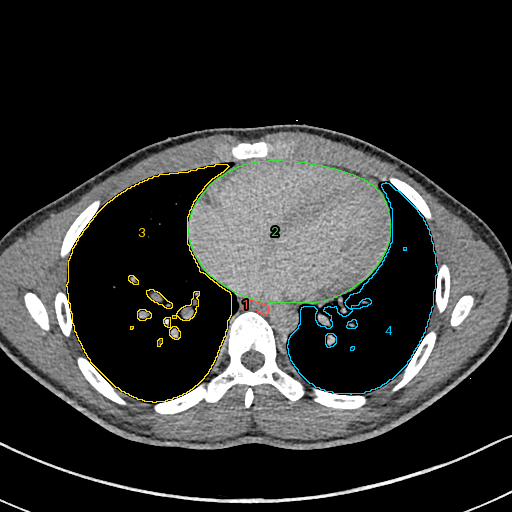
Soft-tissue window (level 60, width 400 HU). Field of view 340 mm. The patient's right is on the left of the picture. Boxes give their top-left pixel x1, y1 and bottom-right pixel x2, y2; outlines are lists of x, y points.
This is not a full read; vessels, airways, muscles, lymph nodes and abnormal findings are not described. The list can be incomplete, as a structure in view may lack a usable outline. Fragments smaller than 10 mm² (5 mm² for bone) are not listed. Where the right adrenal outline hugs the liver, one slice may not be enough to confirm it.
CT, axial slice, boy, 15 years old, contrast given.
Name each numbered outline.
1: esophagus
2: heart
3: right lung
4: left lung
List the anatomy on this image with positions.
- Right lung: outline [215, 164, 229, 166, 213, 178, 193, 202, 187, 217, 187, 243, 199, 270, 231, 294, 231, 315, 225, 336, 208, 373, 192, 389, 165, 401, 137, 399, 115, 387, 90, 362, 78, 340, 68, 302, 68, 260, 78, 237, 96, 213, 127, 188, 159, 174, 187, 172] with a hole [150, 289, 158, 292, 172, 306, 167, 308, 152, 300, 146, 293] with a hole [195, 291, 199, 292, 196, 311, 191, 318, 183, 320, 176, 314, 191, 304] with a hole [140, 309, 148, 311, 151, 316, 140, 320, 137, 317] with a hole [173, 326, 180, 332, 177, 339, 169, 334]; area 116.2 cm²
- Heart: outline [268, 160, 306, 162, 341, 170, 366, 180, 381, 193, 390, 219, 389, 242, 382, 258, 365, 279, 324, 301, 267, 302, 232, 291, 204, 270, 188, 234, 190, 214, 196, 201, 213, 181, 226, 172, 243, 164]; area 102.6 cm²
- Esophagus: outline [243, 299, 248, 299, 267, 305, 269, 308, 268, 313, 266, 315, 263, 315, 254, 309, 243, 309, 240, 305]; area 1.3 cm²
- Vertebral canal: x1=242 y1=352 x2=263 y2=370
- Left lung: outline [385, 182, 417, 209, 429, 229, 437, 266, 433, 306, 419, 344, 407, 364, 392, 379, 364, 393, 325, 391, 309, 383, 298, 372, 288, 354, 288, 339, 300, 323, 303, 306, 314, 306, 317, 323, 327, 328, 332, 322, 331, 316, 323, 311, 324, 307, 336, 306, 340, 314, 347, 315, 352, 310, 345, 305, 345, 300, 358, 292, 382, 263, 392, 241, 392, 209, 381, 187] with a hole [366, 298, 371, 301, 366, 306, 351, 307] with a hole [353, 319, 357, 325, 348, 328, 347, 323] with a hole [328, 333, 336, 337, 336, 342, 329, 347, 325, 343]; area 67.0 cm²
- Bone: outline [27, 293, 34, 294, 45, 308, 48, 317, 48, 329, 46, 330, 42, 328, 29, 312, 24, 299]; x1=55 y1=292 x2=71 y2=335; outline [96, 201, 99, 202, 99, 204, 94, 214, 82, 229, 68, 252, 62, 255, 62, 243, 71, 225, 86, 208]; outline [79, 358, 85, 359, 110, 385, 114, 392, 124, 401, 124, 403, 118, 403, 100, 393, 86, 379, 79, 368]; outline [246, 312, 254, 312, 267, 322, 275, 343, 275, 363, 281, 371, 301, 385, 303, 394, 292, 401, 270, 383, 237, 383, 230, 386, 215, 402, 208, 402, 202, 398, 187, 409, 172, 414, 156, 411, 155, 407, 158, 404, 179, 398, 200, 386, 206, 391, 208, 385, 227, 369, 230, 364, 228, 340, 231, 325, 238, 316] with a hole [251, 347, 265, 357, 263, 366, 253, 373, 240, 363, 240, 356]; x1=232 y1=142 x2=267 y2=159; x1=245 y1=388 x2=253 y2=407; x1=315 y1=390 x2=365 y2=409; outline [391, 178, 395, 178, 404, 182, 414, 189, 426, 203, 429, 209, 430, 217, 426, 217, 391, 182]; outline [430, 332, 433, 332, 435, 334, 435, 341, 425, 363, 407, 383, 395, 390, 394, 388, 402, 380, 405, 370, 418, 347, 423, 339]; x1=436 y1=265 x2=450 y2=311; outline [463, 296, 470, 296, 473, 299, 473, 302, 467, 315, 460, 323, 456, 326, 453, 326, 451, 324, 452, 312, 456, 304]
- Body surface (skin): outline [274, 124, 324, 128, 353, 136, 388, 152, 474, 213, 510, 254, 510, 329, 464, 379, 408, 420, 358, 443, 305, 451, 261, 443, 218, 449, 180, 449, 138, 443, 109, 431, 47, 389, 1, 352, 1, 236, 35, 211, 150, 144, 208, 128, 255, 128]